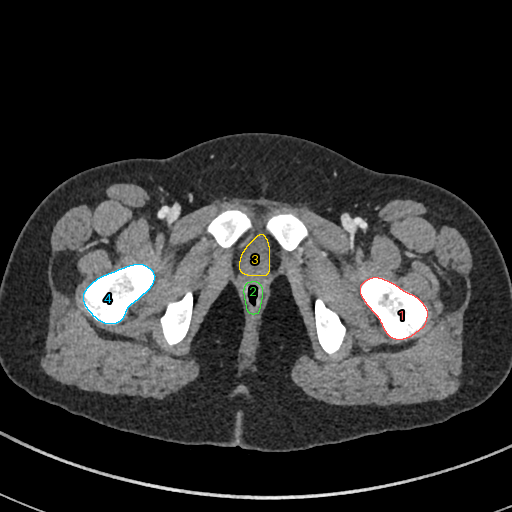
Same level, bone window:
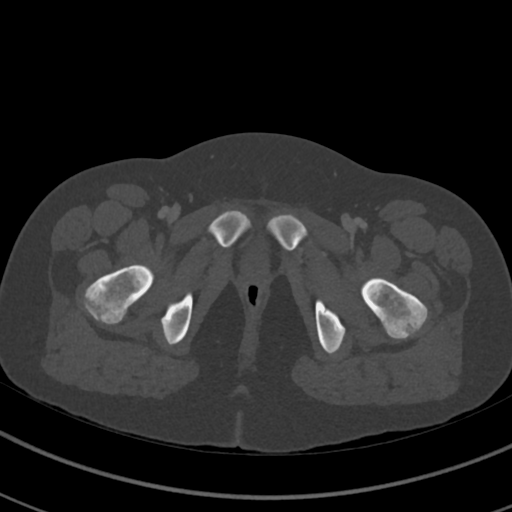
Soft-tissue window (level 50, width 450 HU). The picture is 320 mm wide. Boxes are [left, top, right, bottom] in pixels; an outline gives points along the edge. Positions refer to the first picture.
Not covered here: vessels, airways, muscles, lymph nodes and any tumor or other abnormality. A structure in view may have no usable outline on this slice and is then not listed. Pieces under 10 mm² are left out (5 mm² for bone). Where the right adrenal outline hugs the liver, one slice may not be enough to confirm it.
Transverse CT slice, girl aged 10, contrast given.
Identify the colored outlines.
1: left proximal femur
2: rectum
3: urinary bladder
4: right proximal femur
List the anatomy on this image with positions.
- Urinary bladder: [239, 234, 269, 275]; 4.0 cm²
- Rectum: [243, 281, 262, 314]; 2.1 cm²
- Right proximal femur: outline 133,264 143,264 153,271 155,276 152,285 127,308 120,321 104,323 98,320 84,304 84,291 97,278; 10.7 cm²
- Left proximal femur: outline 372,277 387,280 417,297 427,310 424,326 411,336 403,339 390,337 378,317 360,294 360,285; 10.5 cm²
- Other bones: [160, 292, 192, 345]; [208, 210, 250, 247]; [267, 214, 307, 250]; [315, 299, 345, 354]
- Skin surface: outline 250,132 302,138 372,170 435,184 457,196 482,220 510,268 511,278 510,375 485,401 427,427 291,453 268,454 237,447 184,445 113,431 35,399 1,370 1,272 22,228 53,190 76,174 102,164 135,158 164,158 208,140